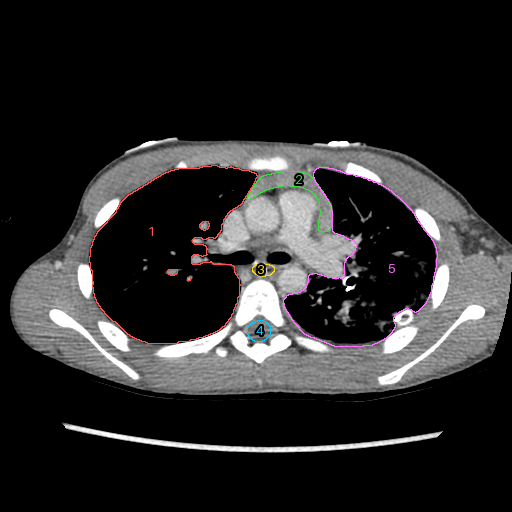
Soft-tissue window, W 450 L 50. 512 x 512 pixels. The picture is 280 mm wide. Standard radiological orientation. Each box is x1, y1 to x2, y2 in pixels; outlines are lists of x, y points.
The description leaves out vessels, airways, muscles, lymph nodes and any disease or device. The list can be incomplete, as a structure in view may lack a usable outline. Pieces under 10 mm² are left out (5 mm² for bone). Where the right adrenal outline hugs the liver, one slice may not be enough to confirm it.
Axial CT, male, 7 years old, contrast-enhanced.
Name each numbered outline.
1: right lung
2: thymus
3: esophagus
4: spinal canal
5: left lung
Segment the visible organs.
Spinal canal: x1=247 y1=320 x2=270 y2=341
Right lung: outline [211, 165, 231, 166, 257, 175, 242, 203, 223, 220, 217, 236, 192, 240, 207, 248, 206, 255, 194, 254, 191, 257, 193, 264, 211, 261, 234, 266, 240, 285, 233, 313, 219, 330, 189, 341, 147, 343, 136, 339, 112, 321, 96, 302, 89, 262, 94, 236, 128, 194, 154, 178, 178, 168]
Left lung: outline [318, 167, 361, 176, 391, 190, 412, 210, 436, 247, 436, 268, 426, 303, 416, 312, 406, 308, 397, 313, 393, 318, 395, 327, 392, 332, 372, 345, 334, 346, 310, 337, 299, 329, 284, 307, 286, 295, 302, 290, 309, 274, 342, 278, 344, 262, 356, 246, 353, 240, 332, 231, 331, 206, 313, 177]
Thymus: outline [281, 171, 304, 172, 309, 174, 314, 179, 325, 194, 331, 207, 331, 227, 329, 230, 323, 232, 318, 230, 318, 219, 320, 214, 318, 200, 310, 191, 302, 187, 284, 185, 267, 189, 250, 199, 246, 198, 256, 181, 261, 176]
Esophagus: x1=252 y1=263 x2=274 y2=276
Bones: outline [52, 309, 61, 310, 76, 321, 88, 332, 100, 347, 134, 371, 138, 376, 137, 378, 132, 378, 120, 367, 108, 359, 80, 332, 70, 327, 60, 326, 53, 321, 49, 315, 49, 312]; x1=77 y1=265 x2=91 y2=296; x1=95 y1=199 x2=118 y2=226; outline [99, 322, 107, 322, 118, 328, 126, 338, 125, 344, 127, 350, 121, 350, 113, 345, 101, 332, 98, 324]; outline [228, 325, 230, 326, 227, 333, 219, 342, 206, 352, 191, 352, 186, 355, 175, 358, 168, 358, 159, 354, 159, 352, 167, 346, 190, 342, 211, 336, 213, 334, 218, 333]; x1=180 y1=163 x2=185 y2=166; x1=216 y1=348 x2=225 y2=355; outline [237, 331, 240, 331, 247, 338, 246, 345, 250, 348, 257, 343, 262, 343, 269, 346, 271, 344, 271, 340, 277, 335, 284, 335, 290, 341, 290, 343, 284, 349, 267, 356, 261, 362, 257, 362, 249, 356, 247, 356, 233, 344, 230, 337]; x1=235 y1=280 x2=283 y2=326; x1=251 y1=157 x2=286 y2=169; x1=297 y1=337 x2=323 y2=349; x1=346 y1=163 x2=380 y2=181; outline [473, 304, 479, 305, 484, 309, 484, 314, 480, 318, 468, 319, 458, 324, 433, 351, 408, 368, 396, 382, 384, 384, 380, 383, 378, 379, 379, 377, 395, 371, 413, 361, 435, 344, 451, 327, 462, 312, 469, 305]; x1=385 y1=327 x2=416 y2=353; outline [418, 209, 426, 212, 434, 220, 439, 231, 438, 239, 432, 236, 422, 225, 415, 213]; x1=432 y1=265 x2=449 y2=307
Skin surface: outline [160, 139, 295, 143, 348, 141, 393, 150, 419, 161, 455, 188, 491, 225, 510, 239, 510, 301, 492, 350, 477, 364, 440, 379, 404, 389, 356, 395, 155, 393, 96, 377, 38, 353, 21, 339, 12, 323, 10, 301, 16, 282, 35, 260, 60, 240, 72, 222, 88, 184, 101, 169, 128, 150]